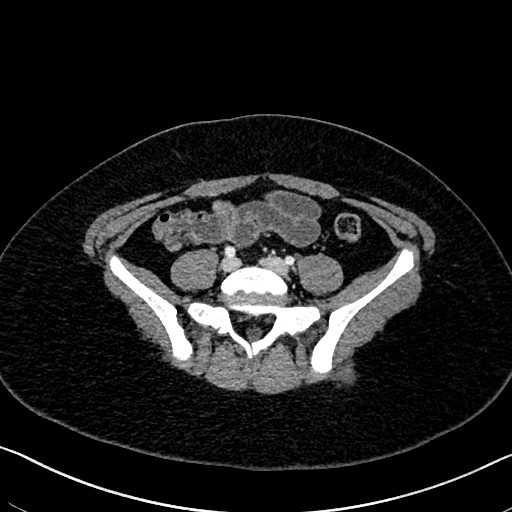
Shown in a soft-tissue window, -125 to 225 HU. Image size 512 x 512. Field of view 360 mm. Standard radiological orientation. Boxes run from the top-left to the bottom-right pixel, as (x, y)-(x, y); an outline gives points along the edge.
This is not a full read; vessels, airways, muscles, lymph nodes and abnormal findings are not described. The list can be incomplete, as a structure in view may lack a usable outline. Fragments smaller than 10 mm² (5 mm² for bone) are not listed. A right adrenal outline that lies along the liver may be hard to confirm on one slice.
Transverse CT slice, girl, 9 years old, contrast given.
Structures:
The small intestine is at outline (276, 190) (295, 193) (319, 204) (321, 208) (317, 217) (319, 237) (310, 245) (299, 247) (289, 243) (277, 230) (268, 228) (263, 230) (256, 241) (249, 246) (242, 247) (232, 242) (226, 223) (213, 211) (213, 202) (226, 200) (238, 206). Large intestine at (152, 208)-(227, 251); (334, 213)-(361, 243). Bones at outline (113, 257) (117, 258) (140, 283) (165, 300) (175, 309) (177, 323) (183, 330) (184, 337) (191, 346) (191, 352) (188, 357) (181, 359) (174, 355) (170, 337) (154, 310) (142, 297) (112, 271) (110, 261); outline (194, 303) (205, 304) (213, 308) (222, 307) (226, 310) (233, 331) (249, 345) (250, 349) (253, 343) (263, 339) (270, 332) (276, 320) (276, 314) (273, 312) (260, 312) (256, 314) (248, 310) (236, 309) (232, 306) (314, 307) (319, 312) (319, 317) (302, 330) (292, 334) (287, 331) (280, 333) (270, 344) (249, 356) (246, 349) (228, 331) (220, 333) (218, 327) (215, 328) (211, 324) (203, 324) (197, 321) (188, 311) (190, 305); (221, 267)-(286, 294); outline (403, 250) (411, 252) (413, 259) (412, 267) (374, 296) (351, 317) (335, 344) (331, 358) (331, 367) (325, 372) (315, 370) (311, 362) (313, 351) (328, 330) (329, 318) (332, 312) (353, 303) (377, 287) (389, 274). The skin surface is at outline (251, 114) (314, 118) (376, 138) (432, 172) (471, 209) (489, 232) (511, 268) (511, 379) (475, 417) (415, 449) (373, 463) (339, 469) (255, 471) (171, 461) (91, 439) (37, 416) (1, 385) (0, 253) (22, 225) (71, 182) (144, 138) (181, 124).